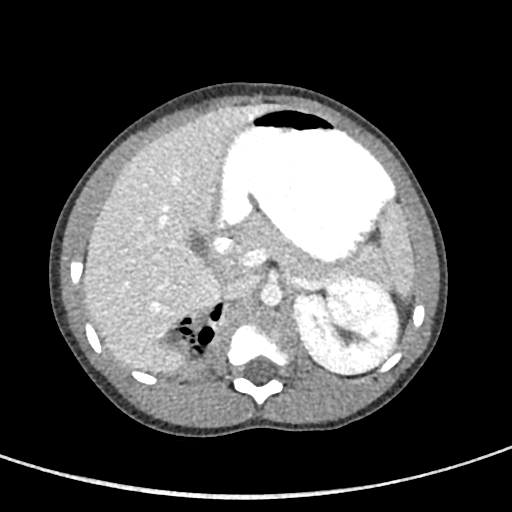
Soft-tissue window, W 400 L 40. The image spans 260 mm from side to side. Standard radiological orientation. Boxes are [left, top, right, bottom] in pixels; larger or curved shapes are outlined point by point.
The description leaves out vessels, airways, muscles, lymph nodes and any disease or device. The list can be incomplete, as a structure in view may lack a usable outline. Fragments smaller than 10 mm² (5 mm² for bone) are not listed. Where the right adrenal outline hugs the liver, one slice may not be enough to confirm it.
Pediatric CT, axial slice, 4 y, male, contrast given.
Structures:
| Organ or tissue | Where |
|---|---|
| Liver | outline 254,104 273,104 273,107 244,121 223,152 217,174 213,233 210,236 196,227 188,227 184,232 188,250 207,263 222,283 220,294 211,303 180,314 159,336 159,345 179,355 186,368 180,372 157,373 128,367 104,345 85,301 88,245 110,190 127,164 169,130 220,108 |
| Large intestine | outline 219,298 223,299 226,304 226,324 221,339 208,365 200,369 189,370 188,364 182,355 160,344 162,334 181,315 205,308 |
| Gallbladder | [186, 228, 212, 261] |
| Duodenum | [212, 231, 237, 262] |
| Stomach | outline 279,107 308,110 335,122 380,162 396,186 395,197 387,204 363,243 344,259 332,263 315,259 287,238 260,209 255,209 235,230 215,227 219,174 231,140 251,118 |
| Pancreas | outline 256,211 261,212 291,244 317,262 336,264 358,254 360,257 360,272 356,275 349,275 339,270 323,277 308,278 284,271 280,262 262,246 252,247 235,255 233,252 239,239 236,231 |
| Spinal canal | [244, 357, 277, 386] |
| Left kidney | outline 345,277 366,278 379,285 392,299 398,316 397,340 390,354 375,367 355,374 335,373 318,363 305,347 294,316 297,296 317,292 330,282 |
| Spleen | outline 392,202 397,202 402,210 414,261 414,288 407,301 396,291 387,290 364,275 361,269 364,256 380,240 378,223 |
| Bones | [71, 262, 82, 283]; [86, 324, 101, 352]; [132, 371, 156, 384]; outline 245,325 254,326 259,334 263,334 271,343 273,343 278,351 286,356 285,362 281,365 265,355 259,354 242,364 234,365 228,356 228,352 231,348 232,336 240,327; outline 237,378 244,378 257,387 263,386 272,380 276,380 282,385 282,388 280,391 270,394 261,403 259,403 249,393 241,392 236,389 234,385 234,380; [381, 353, 400, 371]; [413, 305, 424, 326] |
| Skin surface | outline 229,82 297,86 327,96 361,115 401,153 417,179 441,232 447,264 447,298 443,322 433,348 411,380 392,399 369,415 341,427 316,431 251,429 211,437 183,437 158,431 127,415 95,385 66,343 54,316 49,287 51,242 60,212 82,175 117,135 146,113 192,90 |